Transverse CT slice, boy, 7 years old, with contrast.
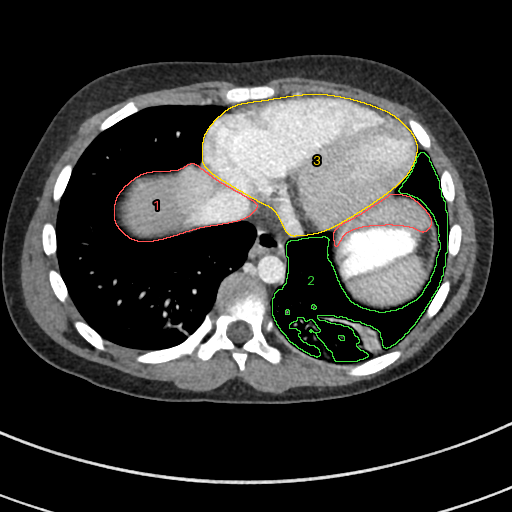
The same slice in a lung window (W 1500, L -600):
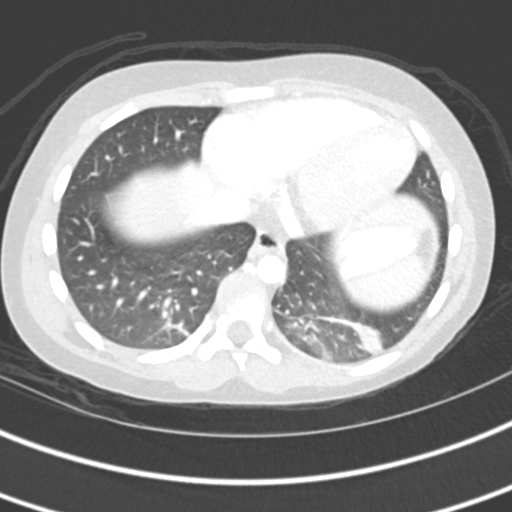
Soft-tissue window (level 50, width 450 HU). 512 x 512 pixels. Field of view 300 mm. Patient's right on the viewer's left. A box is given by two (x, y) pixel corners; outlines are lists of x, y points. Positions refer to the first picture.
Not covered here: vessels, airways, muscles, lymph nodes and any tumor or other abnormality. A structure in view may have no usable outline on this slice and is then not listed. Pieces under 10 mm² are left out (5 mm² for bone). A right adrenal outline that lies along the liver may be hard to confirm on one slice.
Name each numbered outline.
1: liver
2: left lung
3: heart
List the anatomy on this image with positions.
- Right lung: outline (158, 106) (219, 106) (221, 112) (203, 132) (196, 161) (190, 159) (172, 169) (141, 171) (105, 197) (113, 225) (127, 239) (144, 244) (237, 222) (250, 224) (255, 229) (255, 238) (243, 262) (235, 269) (229, 267) (228, 273) (219, 281) (213, 303) (194, 331) (190, 332) (183, 321) (172, 321) (171, 297) (163, 301) (161, 317) (165, 321) (161, 328) (167, 331) (175, 329) (184, 339) (176, 345) (155, 349) (116, 343) (100, 334) (85, 319) (60, 271) (56, 228) (60, 202) (86, 149) (105, 130) (125, 118)
- Liver: outline (190, 163) (253, 200) (257, 204) (256, 209) (237, 221) (200, 227) (153, 241) (137, 241) (125, 235) (114, 220) (115, 200) (123, 187) (140, 174) (177, 170); outline (389, 194) (402, 194) (410, 196) (417, 201) (429, 214) (431, 218) (430, 227) (422, 232) (402, 225) (363, 226) (347, 232) (338, 245) (334, 245) (333, 232) (339, 225) (360, 214)
- Heart: outline (302, 94) (350, 98) (389, 112) (411, 131) (417, 152) (407, 175) (372, 204) (329, 229) (293, 236) (285, 231) (270, 207) (221, 180) (204, 166) (202, 142) (213, 121) (232, 106)
- Vertebral canal: (227, 320)-(252, 343)
- Esophagus: (248, 226)-(284, 259)
- Left lung: outline (420, 152) (429, 157) (447, 212) (447, 252) (437, 290) (409, 331) (387, 348) (382, 345) (380, 333) (369, 325) (341, 316) (318, 315) (320, 320) (353, 330) (359, 339) (356, 345) (368, 354) (357, 361) (335, 361) (316, 334) (309, 331) (320, 330) (315, 323) (298, 317) (289, 327) (299, 330) (298, 335) (304, 342) (319, 349) (319, 356) (310, 355) (288, 340) (272, 315) (274, 293) (286, 282) (287, 242) (327, 237) (327, 257) (341, 287) (352, 302) (363, 308) (384, 312) (415, 300) (430, 280) (440, 248) (438, 226) (433, 215) (419, 199) (398, 191)
- Stomach: outline (374, 227) (401, 227) (413, 230) (420, 236) (419, 245) (410, 255) (353, 279) (342, 281) (336, 265) (336, 254) (340, 244) (350, 233)
- Spleen: outline (412, 255) (420, 256) (424, 260) (427, 268) (427, 279) (418, 295) (400, 305) (385, 309) (368, 307) (357, 302) (344, 285) (346, 282)
- Bone: (42, 224)-(55, 254); outline (52, 271) (59, 275) (65, 285) (66, 295) (62, 301) (55, 294) (51, 286) (49, 278) (50, 272); outline (66, 166) (70, 167) (69, 178) (61, 195) (57, 199) (55, 199) (54, 186) (58, 176); outline (77, 322) (85, 324) (100, 337) (102, 341) (102, 349) (93, 345) (78, 331) (76, 327); outline (130, 102) (132, 102) (136, 108) (135, 111) (108, 127) (103, 129) (101, 128) (101, 125) (107, 118); outline (206, 317) (209, 318) (211, 326) (190, 353) (183, 353) (178, 357) (159, 363) (143, 362) (138, 359) (139, 357) (147, 353) (172, 348) (183, 343) (202, 325); outline (249, 296) (259, 299) (263, 305) (260, 331) (266, 344) (279, 353) (279, 360) (274, 363) (254, 351) (244, 349) (244, 345) (254, 334) (251, 324) (240, 318) (231, 321) (226, 327) (225, 334) (232, 343) (232, 348) (217, 349) (205, 360) (199, 357) (198, 352) (200, 347) (216, 332) (217, 320) (223, 315) (230, 316) (232, 314) (231, 308) (237, 302) (241, 302); (226, 87)-(273, 101); (233, 353)-(246, 370); (268, 323)-(271, 328); outline (392, 352) (398, 352) (399, 355) (395, 360) (385, 367) (373, 373) (365, 375) (355, 375) (351, 373) (351, 371) (358, 366) (377, 357); (410, 121)-(430, 147); outline (446, 282) (449, 285) (446, 296) (439, 309) (431, 316) (428, 314) (430, 304) (441, 286); (441, 171)-(454, 201); (449, 225)-(461, 254)
- Body surface (skin): outline (308, 54) (365, 58) (409, 75) (432, 93) (453, 116) (479, 160) (493, 213) (491, 264) (478, 305) (446, 344) (420, 368) (390, 383) (348, 397) (299, 403) (147, 399) (91, 383) (51, 365) (34, 352) (16, 329) (1, 297) (1, 231) (21, 175) (44, 132) (64, 104) (93, 80) (139, 64) (245, 62)